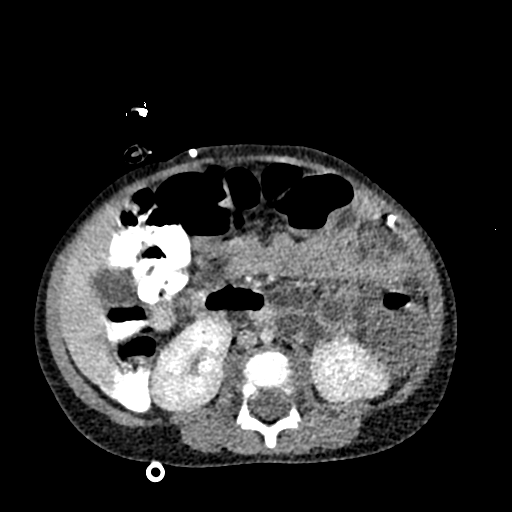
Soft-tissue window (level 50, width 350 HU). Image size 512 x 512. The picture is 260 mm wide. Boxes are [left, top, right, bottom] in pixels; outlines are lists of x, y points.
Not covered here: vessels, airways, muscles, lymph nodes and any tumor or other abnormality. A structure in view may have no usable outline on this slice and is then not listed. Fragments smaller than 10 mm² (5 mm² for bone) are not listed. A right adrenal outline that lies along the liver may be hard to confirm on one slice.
CT, axial slice, 3-year-old boy, contrast given.
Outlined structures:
The liver is at outline 115,202 118,203 117,214 109,243 89,275 113,360 112,384 107,387 91,380 72,358 61,330 59,296 64,266 76,240 100,213. Gallbladder at [90, 265, 136, 305]. Small intestine at outline 235,163 249,166 257,173 260,197 266,204 273,203 309,174 329,172 349,179 379,208 395,217 421,267 428,300 390,288 372,301 358,337 345,331 327,331 317,338 311,351 306,351 286,343 271,324 275,305 264,288 277,284 282,279 278,275 258,273 243,275 239,279 223,277 202,285 191,294 188,308 192,319 178,329 179,308 173,294 158,302 140,299 134,274 129,268 101,263 112,239 122,199 130,191 150,185 155,205 177,222 188,237 224,238 233,227 232,211 225,203 228,191 224,176. Large intestine at outline 170,296 176,302 177,319 171,335 157,355 148,379 150,408 144,413 137,413 109,398 101,389 111,388 115,380 115,362 101,308 136,301 156,304; outline 211,163 220,164 224,168 222,182 226,194 222,203 230,211 231,227 221,236 190,236 175,219 156,204 153,197 154,186 161,179 174,173 183,170 203,170; [259, 161, 305, 202]; outline 392,289 421,300 429,315 429,337 425,353 418,364 396,383 393,382 389,369 362,340 362,331 373,303 379,296. The right kidney is at outline 210,316 222,316 230,325 229,343 216,394 207,403 188,411 163,409 152,399 149,387 161,350 182,329. Duodenum: outline 221,279 247,282 266,293 273,303 271,317 265,323 254,326 236,325 226,316 219,314 195,319 189,305 193,293. The left kidney is at outline 328,333 344,333 358,339 391,374 389,387 382,394 370,399 357,401 324,399 313,383 310,358 318,339. The bones are at outline 244,403 247,408 248,414 267,427 271,427 281,419 286,418 293,408 299,416 297,426 294,428 288,427 281,429 275,436 275,445 273,447 269,447 266,444 265,436 260,431 256,429 244,429 237,422 240,410; [243, 352, 289, 397]. The skin surface is at outline 243,143 303,146 325,152 376,182 416,218 435,244 453,289 457,340 451,374 443,397 429,419 402,442 377,453 316,463 175,467 152,472 93,443 73,425 60,407 46,381 36,351 34,312 40,278 54,246 70,223 137,159 165,159 194,148.